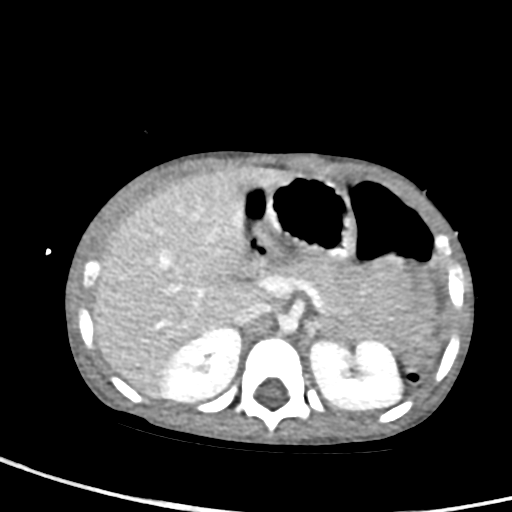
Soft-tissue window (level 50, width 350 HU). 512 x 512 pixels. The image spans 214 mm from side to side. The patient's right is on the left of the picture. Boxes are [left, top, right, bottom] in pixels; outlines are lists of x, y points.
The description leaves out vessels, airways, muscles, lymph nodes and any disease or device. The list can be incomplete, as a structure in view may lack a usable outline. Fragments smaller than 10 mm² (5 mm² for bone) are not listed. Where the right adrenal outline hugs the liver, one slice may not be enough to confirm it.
CT, axial slice, 4 y, girl, contrast given.
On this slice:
Vertebral canal: [257, 378, 288, 408]
Liver: outline 240,166 296,172 269,185 253,184 243,189 238,275 283,304 239,327 219,325 180,343 159,369 157,390 161,399 154,399 118,375 98,347 94,329 94,298 104,248 115,228 162,190 194,176
Stomach: outline 297,174 327,178 343,192 351,228 351,248 346,259 331,259 308,253 288,244 274,232 268,211 270,193 276,184
Pancreas: outline 309,257 317,257 325,263 333,276 337,291 345,305 377,337 363,340 343,340 322,335 319,319 328,317 330,313 318,291 305,279 294,276 280,276 276,272 277,268 283,264
Duodenum: [240, 233, 287, 280]
Small bowel: outline 387,257 422,267 440,263 445,269 451,322 445,349 432,373 421,364 399,363 393,350 379,340 380,336 347,305 326,262 327,259 347,261 361,266
Large bowel: [244, 186, 269, 236]; outline 359,177 372,178 388,185 425,217 435,236 436,253 431,265 392,256 379,257 359,265 352,261 354,226 344,185; [402, 365, 431, 393]
Right kidney: outline 225,326 235,328 241,336 239,361 229,384 219,394 205,401 180,403 164,398 160,391 160,375 169,358 187,342
Left kidney: outline 318,340 337,342 351,354 356,345 365,341 376,341 386,346 393,355 403,383 401,400 392,406 372,410 346,410 335,406 320,391 310,365 309,349
Bone: [80, 310, 92, 346]; [82, 262, 99, 286]; [112, 377, 141, 402]; [198, 386, 235, 412]; outline 267,339 283,340 295,350 304,381 303,400 309,409 306,417 284,417 271,430 261,418 249,416 242,408 237,410 242,400 242,377 248,356 256,344 with a hole 268,376 278,377 290,395 289,401 274,412 260,405 252,397 257,385; [308, 389, 322, 410]; [380, 401, 411, 422]; [436, 338, 458, 380]; [437, 236, 449, 254]; [449, 267, 463, 306]
Body surface (skin): outline 214,150 309,152 358,158 404,176 423,190 442,212 456,232 469,263 475,312 463,365 447,395 424,420 393,437 371,443 319,447 263,446 165,430 112,409 92,392 72,355 64,309 68,267 82,232 104,201 137,174 175,157